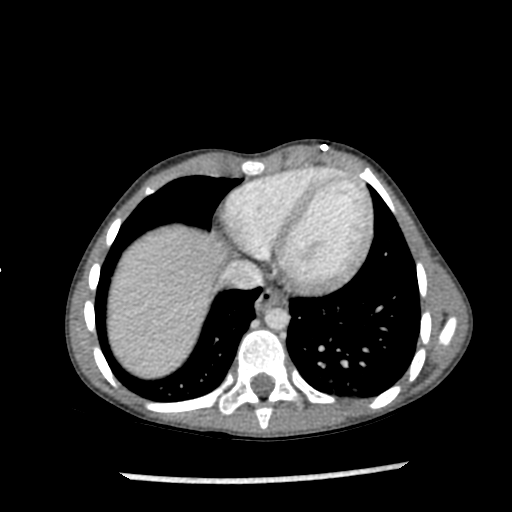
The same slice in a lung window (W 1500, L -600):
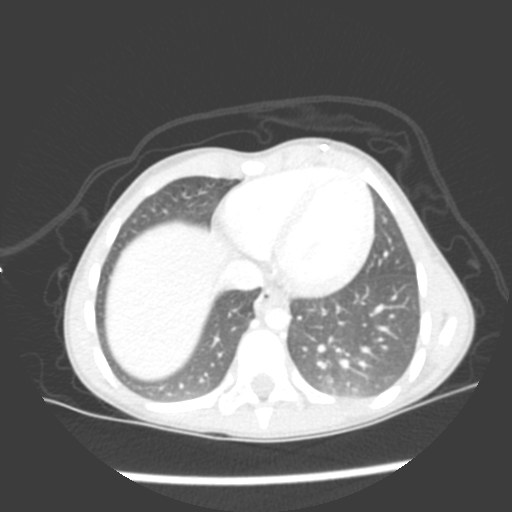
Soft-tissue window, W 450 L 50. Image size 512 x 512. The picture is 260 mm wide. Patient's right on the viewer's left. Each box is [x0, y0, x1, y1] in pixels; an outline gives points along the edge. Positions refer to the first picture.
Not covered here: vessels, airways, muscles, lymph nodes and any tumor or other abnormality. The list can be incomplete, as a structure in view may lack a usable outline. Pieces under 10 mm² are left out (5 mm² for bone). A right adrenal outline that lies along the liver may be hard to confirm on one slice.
Axial CT, girl aged 7, IV and oral contrast given.
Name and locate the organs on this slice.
Spinal canal at [252, 375, 274, 394]. Right lung: outline 194,174 235,177 241,181 219,204 207,230 180,224 166,225 147,232 123,253 107,300 107,335 114,355 136,376 147,379 165,376 190,353 210,303 218,292 257,287 261,292 255,302 255,317 241,338 234,360 221,383 198,397 152,401 127,389 116,378 102,352 94,312 96,288 104,258 120,226 135,206 170,180. Left lung: outline 373,192 395,220 415,267 419,329 413,354 404,371 376,393 364,390 349,379 336,383 329,374 319,375 321,382 313,385 300,372 288,350 288,329 292,320 290,304 297,298 329,296 359,272 374,241 with a hole 380,303 386,307 371,316 369,314 with a hole 335,346 350,354 349,370 343,370 337,362 340,356 335,352 with a hole 318,359 330,362 325,370 315,364. The heart is at outline 313,165 350,172 362,180 371,200 372,237 363,260 344,283 320,294 304,295 295,292 266,263 234,242 222,227 220,210 229,195 251,180. The esophagus is at [256, 290, 275, 309]. Liver at outline 171,225 217,232 230,242 234,250 226,260 220,286 187,356 171,373 145,379 126,370 112,349 107,323 108,295 125,249 145,234. Skeleton: [83, 301, 94, 330]; [88, 264, 99, 289]; [93, 348, 115, 385]; [106, 218, 120, 245]; [146, 188, 152, 193]; outline 229,375 232,377 232,381 223,388 213,403 208,407 202,407 182,412 159,412 149,409 147,407 148,404 174,403 200,398 220,388 227,380; outline 258,330 270,332 279,341 284,354 283,365 286,377 296,395 289,400 270,401 269,396 275,387 275,380 272,376 261,371 253,375 249,382 258,400 241,403 231,413 226,414 220,409 220,399 235,386 238,380 238,354 242,342 248,334; [242, 162, 263, 174]; [256, 408, 271, 428]; outline 294,370 314,390 333,398 333,401 327,403 312,402 307,395 294,383 292,379 292,373; outline 366,168 369,169 386,191 393,204 393,210 390,208 377,190 370,183 359,176; [370, 386, 399, 408]; [410, 349, 425, 380]; [417, 263, 426, 295]; [420, 312, 431, 343]; [439, 318, 455, 344]. The outer skin contour is at outline 302,139 337,142 365,154 383,169 406,199 459,282 471,310 469,342 454,368 426,394 377,421 336,433 278,441 246,440 220,433 193,433 161,427 116,407 96,394 81,379 69,355 65,331 66,304 72,280 88,245 118,201 146,171 173,156 200,149 256,152.